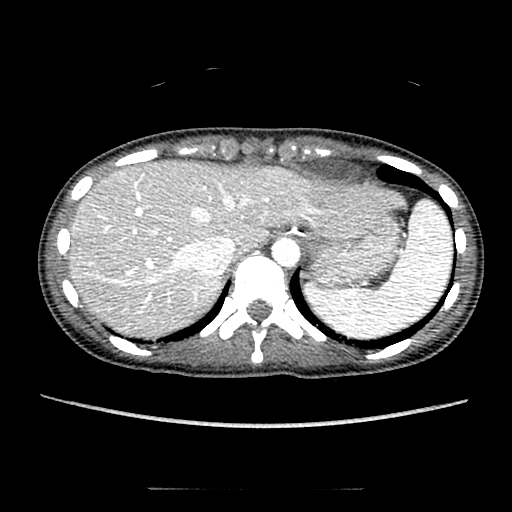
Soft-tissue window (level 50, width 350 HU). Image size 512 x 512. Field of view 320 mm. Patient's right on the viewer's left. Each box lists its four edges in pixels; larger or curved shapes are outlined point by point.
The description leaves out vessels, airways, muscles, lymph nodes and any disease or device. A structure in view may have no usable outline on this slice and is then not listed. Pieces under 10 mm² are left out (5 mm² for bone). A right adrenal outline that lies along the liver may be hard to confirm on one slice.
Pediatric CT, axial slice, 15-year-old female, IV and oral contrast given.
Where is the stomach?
Outline (390, 212) (394, 214) (400, 228) (401, 245) (391, 265) (380, 277) (370, 282) (331, 288) (318, 284) (309, 276) (306, 271) (307, 241) (315, 239) (321, 242) (345, 243) (358, 240) (373, 231).
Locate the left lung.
Outline (294, 277) (297, 278) (299, 291) (308, 311) (307, 314) (304, 314) (301, 311) (292, 295) (290, 283); outline (383, 166) (390, 166) (397, 170) (415, 176) (432, 192) (425, 191) (412, 185) (396, 183) (393, 181) (387, 181) (383, 179) (378, 172) (379, 169); left=393, top=331, right=409, bottom=340.
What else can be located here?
- Liver: outline (162, 159) (240, 167) (282, 166) (303, 176) (338, 176) (352, 185) (387, 188) (401, 194) (404, 202) (401, 209) (390, 210) (370, 230) (348, 240) (319, 239) (311, 227) (299, 222) (274, 225) (261, 245) (246, 251) (235, 261) (213, 304) (202, 316) (167, 335) (130, 337) (101, 322) (78, 296) (69, 267) (71, 226) (83, 197) (107, 174) (125, 166)
- Right lung: outline (226, 287) (227, 290) (218, 312) (204, 327) (192, 336) (179, 341) (169, 341) (166, 339) (166, 337) (171, 333) (191, 324) (200, 318) (214, 304)
- Spinal canal: left=246, top=298, right=273, bottom=321
- Esophagus: left=276, top=224, right=312, bottom=239
- Spleen: outline (421, 197) (428, 198) (442, 209) (453, 242) (449, 280) (434, 306) (409, 326) (376, 338) (348, 337) (323, 322) (304, 298) (304, 283) (312, 282) (321, 288) (334, 290) (354, 287) (377, 289) (383, 286) (406, 246) (409, 217)
- Skeleton: left=57, top=229, right=69, bottom=253; left=62, top=280, right=77, bottom=305; left=72, top=177, right=91, bottom=199; outline (113, 336) (126, 340) (136, 347) (142, 350) (146, 350) (149, 353) (147, 355) (138, 355) (119, 349) (110, 340); outline (144, 150) (153, 150) (155, 152) (155, 155) (152, 158) (144, 161) (128, 163) (123, 165) (117, 164) (117, 162) (121, 158) (135, 152) (140, 152); left=181, top=148, right=194, bottom=153; outline (254, 255) (263, 256) (277, 266) (288, 298) (301, 315) (324, 335) (323, 340) (316, 340) (306, 331) (300, 337) (294, 337) (275, 323) (264, 327) (262, 323) (271, 313) (272, 307) (261, 298) (252, 300) (246, 308) (253, 323) (240, 324) (226, 338) (220, 336) (218, 329) (207, 335) (201, 334) (232, 294) (235, 272) (240, 263); left=252, top=330, right=265, bottom=362; left=317, top=150, right=328, bottom=155; outline (403, 340) (408, 340) (409, 344) (401, 351) (393, 355) (377, 359) (371, 359) (369, 357) (371, 354) (379, 352); outline (381, 156) (392, 156) (406, 160) (415, 165) (419, 169) (419, 172) (415, 173) (411, 171) (405, 171) (395, 167) (383, 161) (380, 158); left=439, top=185, right=457, bottom=207; left=444, top=284, right=459, bottom=308; left=455, top=229, right=465, bottom=252
- Outer skin contour: outline (212, 126) (325, 128) (362, 134) (408, 150) (450, 176) (473, 209) (483, 243) (481, 290) (471, 316) (458, 335) (434, 356) (405, 369) (332, 379) (289, 376) (213, 379) (151, 373) (116, 367) (93, 357) (77, 345) (51, 314) (38, 276) (40, 235) (56, 196) (78, 169) (120, 144) (159, 132)